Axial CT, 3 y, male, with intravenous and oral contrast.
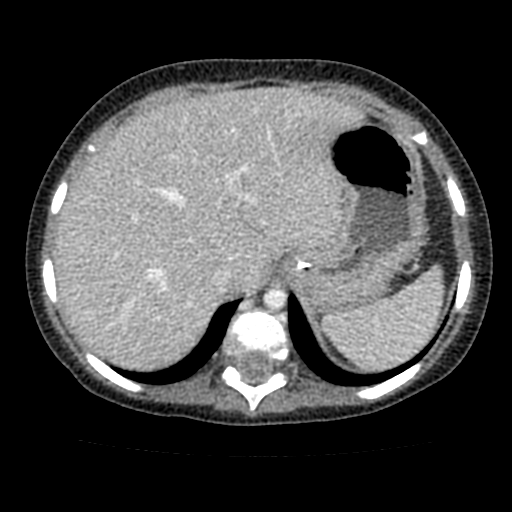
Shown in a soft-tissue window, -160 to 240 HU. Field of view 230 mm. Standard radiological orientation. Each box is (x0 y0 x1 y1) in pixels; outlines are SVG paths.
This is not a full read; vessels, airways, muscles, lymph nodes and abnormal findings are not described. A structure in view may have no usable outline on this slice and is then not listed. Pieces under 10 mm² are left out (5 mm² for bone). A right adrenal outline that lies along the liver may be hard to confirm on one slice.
On this slice:
Spinal canal: (242 353 270 381)
Right lung: outline M227 304H234V308L221 340L207 359L193 372L183 378L164 383L148 381L135 377V375H148L162 372L181 362L201 342L218 310Z
Left lung: outline M293 302L296 304L303 318L309 335L317 351L332 369L342 375V380H339V374L337 375L336 379L330 371L324 374L315 370L310 366L298 350L294 342L290 327V311L291 304Z
Liver: outline M278 87L314 92L365 114L362 120L335 130L328 142L327 162L341 185L343 200L341 217L330 241L320 249L277 259L250 295L217 304L192 348L169 365L153 370H133L93 353L77 337L62 313L55 271L60 217L85 164L119 126L150 108L208 94Z
Spleen: outline M437 264L444 277L439 318L429 339L405 361L369 371L346 358L325 334L321 325L325 317L393 296Z
Stomach: outline M360 122H374L388 128L419 152L426 214L425 244L417 257L392 276L383 295L354 307L321 313L290 282L282 264L293 256L319 252L334 239L344 214L345 196L342 182L329 162V145L338 130Z
Bones: (43 260 56 301); (51 183 67 213); outline M88 354L97 358L123 378L139 386V389L135 391L127 389L102 375L88 361Z; outline M229 366L234 368L238 372L240 375V380L242 382L252 387H256L266 383L273 375L278 373H280L283 376L285 383L282 386L264 395L255 407L251 409L250 403L246 397L237 389L229 385L222 376L224 371Z; (224 311 288 359); outline M418 364L419 367L416 372L409 379L397 387L375 398H366L359 395V392L362 390L372 388L381 384Z; (413 132 426 143); (447 178 464 215); (456 262 470 308)
Skin surface: outline M210 58H309L360 66L406 89L447 130L469 165L485 204L491 235L492 275L487 306L477 334L459 363L440 380L393 405L355 417L281 425H224L145 413L108 401L84 387L50 349L31 308L25 269L30 213L50 162L80 118L120 83L158 66Z